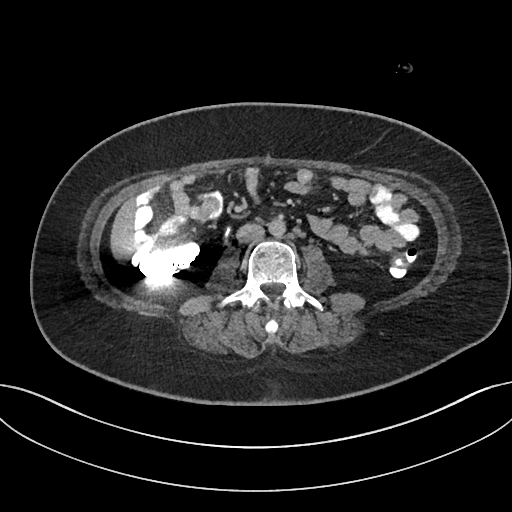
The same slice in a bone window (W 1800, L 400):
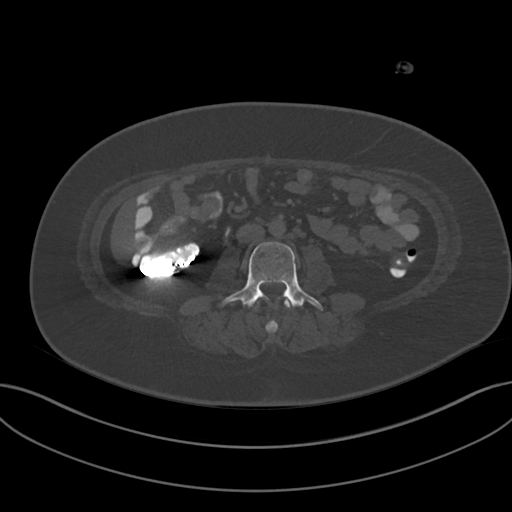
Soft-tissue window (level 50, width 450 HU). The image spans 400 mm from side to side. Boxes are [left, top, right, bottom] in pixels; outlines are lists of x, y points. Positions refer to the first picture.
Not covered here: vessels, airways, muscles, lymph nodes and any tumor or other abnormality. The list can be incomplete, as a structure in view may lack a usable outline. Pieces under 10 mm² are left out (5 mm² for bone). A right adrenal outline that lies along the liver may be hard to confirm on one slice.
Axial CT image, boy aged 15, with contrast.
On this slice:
Liver: [110, 197, 134, 263]. Large intestine: [132, 241, 199, 279]; [224, 226, 229, 237]; [389, 246, 418, 278]. The small intestine is at outline 191,173 196,173 193,183 186,184 183,188 190,198 190,204 198,205 201,202 195,195 218,190 222,196 218,217 198,227 178,244 143,253 134,251 137,195 161,184 161,189 150,203 153,218 144,227 144,231 150,235 175,211 169,190 170,183; [244, 167, 260, 205]; [284, 168, 312, 194]; outline 333,175 345,179 363,179 372,185 379,183 394,193 406,195 407,201 400,208 412,209 417,214 418,221 413,223 419,229 418,236 402,247 392,247 390,251 380,250 371,244 366,249 367,254 360,255 356,250 352,254 343,252 334,242 316,234 307,220 308,213 326,217 334,224 345,225 348,228 348,235 362,242 364,241 359,230 364,225 377,225 385,231 390,228 377,216 367,194 363,205 350,205 347,200 348,192 343,188 336,189 332,185 330,179. Bones: outline 264,242 278,242 292,250 295,256 294,262 298,285 305,293 318,301 321,308 309,302 306,298 300,306 291,304 287,307 283,296 286,288 285,284 273,280 264,282 259,286 267,299 260,297 250,306 243,304 239,299 223,303 228,296 245,286 248,278 250,256 254,249; [266, 320, 277, 331]. The skin surface is at outline 236,102 316,104 370,112 414,126 462,155 487,187 510,246 510,300 492,332 474,347 406,381 364,395 313,405 201,405 176,401 117,385 63,359 42,334 30,297 30,268 36,234 59,182 86,152 125,128 180,110.